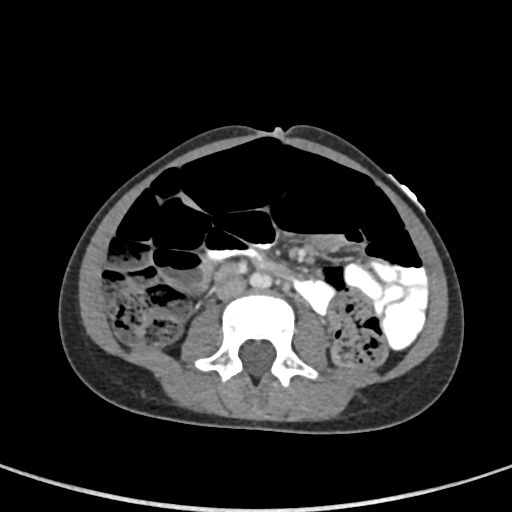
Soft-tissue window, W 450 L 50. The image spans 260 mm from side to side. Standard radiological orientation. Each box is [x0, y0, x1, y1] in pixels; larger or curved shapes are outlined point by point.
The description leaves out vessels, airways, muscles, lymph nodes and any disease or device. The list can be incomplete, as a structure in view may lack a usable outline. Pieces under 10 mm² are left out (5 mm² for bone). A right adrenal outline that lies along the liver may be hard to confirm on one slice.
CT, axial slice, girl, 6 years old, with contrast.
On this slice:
The large intestine is at outline 261,135 276,136 368,174 374,181 375,191 367,220 353,231 328,235 283,231 274,224 270,213 261,208 210,214 212,226 201,248 182,250 158,246 150,253 151,264 159,275 191,297 193,311 183,333 174,342 161,347 142,348 124,344 113,332 98,293 102,259 116,224 141,190 162,169 172,165 180,168 188,161; outline 331,263 342,263 345,266 345,281 361,290 370,299 381,321 388,355 379,367 354,369 336,365 331,360 332,333 326,313 334,291 320,272 321,266. Small intestine at outline 250,210 266,212 278,233 275,244 265,250 270,259 284,263 299,274 317,277 331,290 322,315 296,291 292,283 259,271 245,255 220,261 206,289 199,295 172,283 156,269 152,258 156,248 200,252 214,227 215,216; outline 378,184 387,191 401,212 426,271 427,309 423,325 416,338 397,351 386,337 384,323 371,297 348,280 348,265 364,261 360,247 350,244 335,251 326,251 308,240 312,236 342,236 363,228 374,211. Bones at outline 245,296 270,296 284,301 290,307 293,313 291,350 315,371 314,377 296,374 284,385 272,372 276,348 265,338 248,338 240,344 237,354 241,369 225,380 217,371 200,369 196,365 198,360 211,357 221,347 224,312 230,303. The skin surface is at outline 230,126 246,128 263,136 297,126 320,128 351,144 418,200 449,254 463,305 463,341 457,366 440,396 422,412 390,427 358,433 309,434 210,427 128,411 100,397 76,374 62,345 58,307 66,267 84,230 102,205 134,176 184,142 210,130.